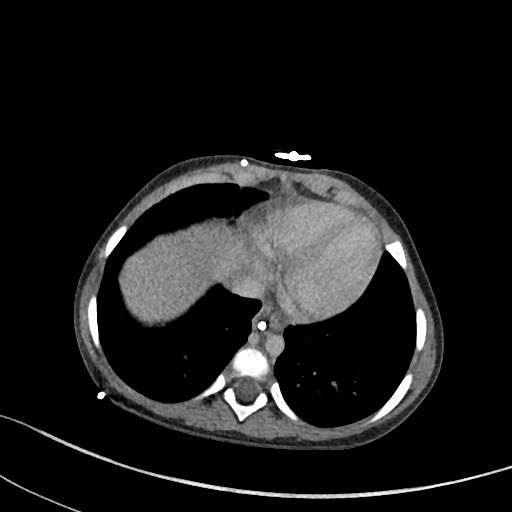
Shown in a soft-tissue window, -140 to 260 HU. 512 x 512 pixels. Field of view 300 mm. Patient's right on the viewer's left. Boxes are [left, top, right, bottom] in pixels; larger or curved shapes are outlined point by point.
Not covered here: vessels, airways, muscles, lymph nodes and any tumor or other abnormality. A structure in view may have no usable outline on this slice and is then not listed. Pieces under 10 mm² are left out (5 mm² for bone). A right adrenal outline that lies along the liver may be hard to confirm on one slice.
Axial CT image, 3 y, male, with contrast.
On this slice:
The vertebral canal is at [232, 376, 260, 401]. The right lung is at outline 200,184 229,184 234,185 240,194 254,190 264,196 246,205 236,203 228,215 209,213 184,225 156,231 129,252 114,276 119,300 115,312 135,332 154,334 170,329 216,288 240,298 256,300 260,305 249,320 251,328 247,338 206,387 180,401 161,401 129,385 110,364 100,340 98,293 110,255 136,221 169,196 with a hole 186,352 189,356 188,360 175,366 174,364. Left lung at outline 386,253 405,275 415,315 415,344 407,368 386,401 364,417 342,425 311,423 288,404 274,372 276,361 286,349 284,331 289,326 308,326 331,320 351,308 363,296 with a hole 331,379 340,387 337,401 329,384. The heart is at outline 290,194 341,204 361,212 375,224 382,241 381,256 360,296 344,310 310,323 291,322 281,312 255,271 248,245 237,224 239,216 255,204. The esophagus is at [252, 307, 284, 334]. The liver is at outline 215,217 235,221 246,247 248,262 263,287 263,295 259,298 240,295 216,282 186,311 167,323 153,327 139,323 126,307 118,283 118,274 126,259 156,234 173,232. Bone at [88, 300, 97, 341]; [106, 228, 125, 253]; [206, 377, 223, 393]; outline 228,389 232,391 235,401 241,406 251,406 261,394 265,396 265,402 263,405 241,419 225,398 225,392; [234, 349, 267, 375]; [272, 385, 293, 417]; outline 407,376 409,376 411,380 407,390 401,399 388,412 377,418 377,414; [387, 242, 405, 265]; [416, 311, 425, 347]. Body surface (skin): outline 210,155 239,155 285,167 344,172 379,193 403,221 437,303 443,330 443,354 437,377 426,396 401,423 383,436 357,447 325,450 227,443 176,431 139,417 107,400 105,393 96,387 80,354 74,328 74,300 84,265 110,223 151,179 174,164.